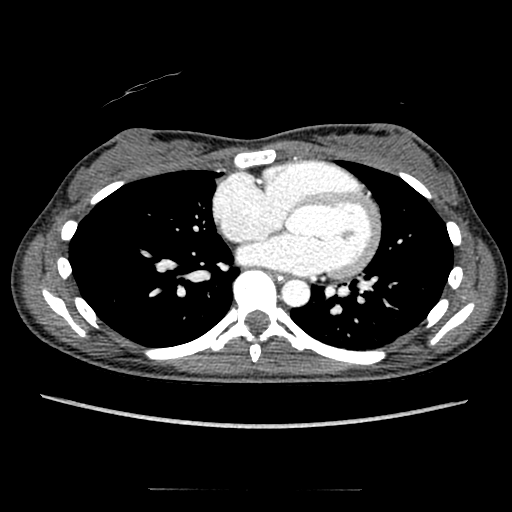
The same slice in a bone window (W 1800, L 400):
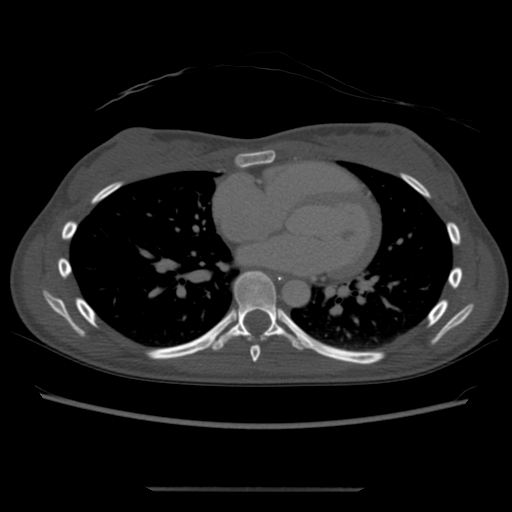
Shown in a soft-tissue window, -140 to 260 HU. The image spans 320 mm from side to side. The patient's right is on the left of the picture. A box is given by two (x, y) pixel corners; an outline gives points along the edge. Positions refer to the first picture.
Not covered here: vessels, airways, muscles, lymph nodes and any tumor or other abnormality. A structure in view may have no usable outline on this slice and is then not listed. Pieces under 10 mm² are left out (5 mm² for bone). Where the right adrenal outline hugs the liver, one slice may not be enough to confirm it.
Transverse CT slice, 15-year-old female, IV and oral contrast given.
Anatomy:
Right breast: outline (136, 128) (191, 131) (212, 140) (217, 147) (212, 151) (195, 155) (125, 165) (96, 180) (75, 201) (64, 207) (69, 181) (75, 167) (116, 135). Right lung at outline (181, 168) (209, 168) (221, 174) (212, 210) (215, 223) (230, 245) (239, 268) (232, 285) (233, 302) (214, 326) (190, 341) (168, 347) (142, 347) (108, 329) (79, 295) (72, 281) (67, 244) (86, 211) (121, 186) (142, 176). The heart is at outline (302, 160) (319, 160) (342, 168) (363, 185) (377, 205) (380, 213) (377, 246) (365, 266) (355, 275) (332, 278) (324, 273) (300, 275) (279, 269) (239, 266) (236, 247) (214, 222) (214, 194) (223, 179) (241, 171). Vertebral canal at outline (254, 310) (260, 310) (264, 312) (268, 315) (270, 320) (270, 323) (266, 329) (260, 333) (254, 333) (250, 331) (244, 323) (246, 315). Esophagus: (271, 272)-(288, 286). Left lung at outline (347, 162) (401, 179) (433, 209) (445, 225) (451, 243) (451, 268) (434, 305) (417, 324) (374, 344) (352, 341) (347, 331) (345, 339) (320, 339) (304, 330) (290, 314) (294, 308) (308, 304) (313, 288) (321, 290) (325, 302) (331, 298) (342, 300) (355, 292) (355, 300) (363, 305) (366, 302) (364, 294) (373, 292) (380, 278) (378, 275) (368, 276) (367, 270) (382, 239) (380, 205) (367, 185) (344, 166) with a hole (390, 281) (399, 283) (390, 290) (387, 287) with a hole (382, 297) (398, 309) (387, 308) (381, 301) with a hole (335, 301) (344, 308) (339, 316) (331, 316) (328, 312). Left breast at outline (364, 123) (399, 126) (416, 135) (434, 150) (455, 173) (461, 189) (463, 210) (459, 212) (454, 209) (423, 176) (404, 163) (363, 151) (298, 138) (303, 132) (324, 125). Bone at outline (45, 290) (54, 297) (59, 298) (64, 303) (70, 317) (83, 330) (83, 335) (80, 335) (75, 331) (62, 316) (51, 308) (44, 297) (43, 292); (58, 258)-(71, 277); (62, 221)-(76, 239); outline (78, 298) (82, 299) (93, 311) (96, 322) (94, 326) (86, 320) (76, 307) (76, 299); outline (114, 182) (120, 182) (121, 184) (116, 189) (98, 201) (94, 203) (91, 201) (92, 198) (101, 189); outline (249, 270) (259, 270) (268, 277) (275, 293) (275, 308) (311, 338) (334, 348) (355, 352) (381, 352) (383, 356) (373, 363) (350, 363) (327, 357) (309, 348) (298, 349) (284, 336) (270, 335) (262, 339) (270, 320) (265, 312) (258, 309) (249, 312) (244, 319) (251, 339) (239, 335) (229, 339) (219, 349) (208, 347) (169, 359) (153, 359) (148, 355) (150, 350) (190, 342) (220, 322) (238, 306) (234, 283) (241, 274); outline (263, 150) (272, 150) (275, 153) (275, 157) (271, 162) (260, 163) (246, 167) (239, 167) (235, 162) (235, 158) (241, 153) (257, 152); (250, 344)-(260, 360); outline (402, 173) (408, 174) (420, 182) (429, 192) (429, 196) (427, 197) (423, 195) (410, 185) (402, 178) (400, 175); outline (441, 300) (445, 300) (447, 302) (447, 308) (442, 316) (435, 323) (429, 325) (428, 315) (430, 311); outline (468, 304) (471, 304) (473, 308) (467, 317) (462, 322) (448, 330) (436, 342) (432, 343) (432, 339) (442, 327) (455, 314); (447, 222)-(461, 245); (448, 268)-(462, 288). Body surface (skin): outline (375, 122) (394, 124) (411, 131) (450, 166) (499, 249) (510, 276) (510, 294) (496, 324) (477, 344) (445, 365) (405, 379) (346, 385) (198, 385) (152, 381) (125, 377) (80, 363) (40, 340) (19, 315) (10, 277) (22, 238) (67, 174) (85, 156) (117, 134) (134, 128) (148, 128) (187, 130) (230, 138) (259, 138) (303, 126).